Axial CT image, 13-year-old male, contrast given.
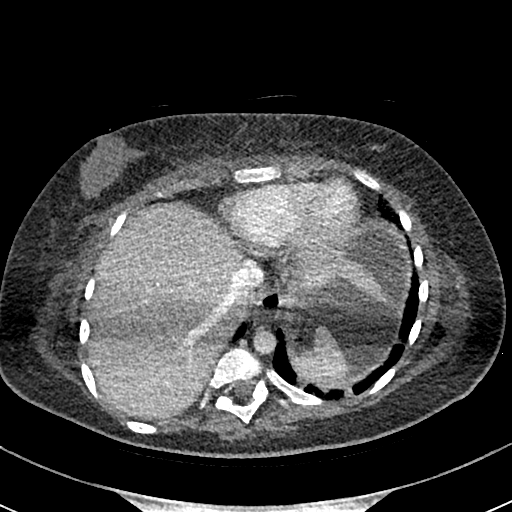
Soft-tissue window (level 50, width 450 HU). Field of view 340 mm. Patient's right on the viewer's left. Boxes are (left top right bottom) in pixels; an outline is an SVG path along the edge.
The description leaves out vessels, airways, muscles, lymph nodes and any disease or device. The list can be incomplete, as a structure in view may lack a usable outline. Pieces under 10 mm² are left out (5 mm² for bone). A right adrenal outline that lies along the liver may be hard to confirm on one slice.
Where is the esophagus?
At (253 290 283 326); 4.0 cm².
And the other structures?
- Liver: outline M170 201L184 203L200 211L241 248L245 259L233 272L231 287L249 291L251 301L197 399L176 415L139 418L119 411L104 397L88 363L89 306L97 287L98 264L112 239L144 208Z; outline M342 256H345L356 262L373 276L383 292L382 301L375 299L352 282L339 275H335L329 283L319 285L312 284L306 280V278L308 277L328 271Z; 120.9 cm²
- Heart: outline M332 177L344 178L353 187L357 215L339 255L323 271L307 273L284 257L256 251L243 242L228 224L225 204L235 194L278 184L316 183Z; 40.2 cm²
- Spinal canal: (234 383 250 398)
- Right lung: (236 326 244 336)
- Left lung: outline M278 331H281L283 335L287 358L295 374V381L293 383H290L284 379L275 370L272 363L274 352L279 341L277 336Z; (308 386 320 394); outline M399 343L402 344L403 350L397 361L364 390L358 393L355 392L354 386L381 366L389 357L393 347Z; outline M413 278H415L417 281V312L406 339L402 341L399 337V331L404 314V309L406 306V300L409 295Z; 8.6 cm²
- Spleen: (291 326 346 385); 9.0 cm²
- Bones: (80 320 89 343); outline M82 364H85L92 373L95 384V391L97 394L96 397L90 391L83 378L81 369Z; (85 279 94 299); (111 213 125 235); (127 422 155 433); outline M236 349L246 351L256 360L259 366V370L255 374L245 379H233L231 381L223 383L218 387L211 385L210 382L214 377L215 369L218 366L219 361L226 354Z; outline M261 380L263 381L267 390V394L265 399L251 415L247 423L234 413L224 409H220L216 406V402L220 396H225L229 398L233 405L247 406L253 401L254 398L252 394L256 385Z; (236 168 279 181); outline M269 371H273L288 384L301 389L307 394L315 396L321 402L318 404L303 405L292 401V399L268 377L267 372Z; (355 173 379 188); outline M391 369H393L394 372L390 380L377 391L370 393V390L375 385L376 382Z; (400 211 411 230); (409 320 420 343); (414 246 422 266); (418 280 428 301)
- Skin surface: outline M212 112L324 114L363 120L407 136L442 167L486 231L497 258L505 294V325L499 349L484 376L470 392L429 418L368 443L284 457L210 459L119 443L33 406L1 381V271L25 215L48 181L78 149L102 134L159 116Z